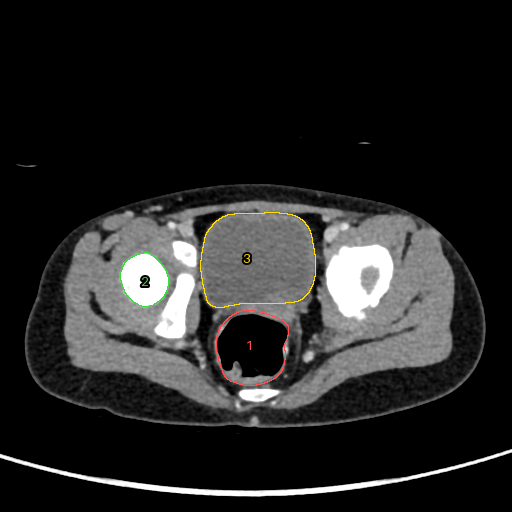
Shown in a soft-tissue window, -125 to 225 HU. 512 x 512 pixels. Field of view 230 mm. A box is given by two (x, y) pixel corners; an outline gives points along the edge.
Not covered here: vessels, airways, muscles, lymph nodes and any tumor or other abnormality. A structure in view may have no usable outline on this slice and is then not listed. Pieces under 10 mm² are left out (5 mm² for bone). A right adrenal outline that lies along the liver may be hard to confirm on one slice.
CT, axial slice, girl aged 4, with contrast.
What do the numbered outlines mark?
1: rectum
2: right femoral head
3: urinary bladder
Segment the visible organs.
Urinary bladder: outline (264, 212) (292, 214) (308, 226) (315, 254) (315, 276) (309, 292) (294, 302) (210, 305) (200, 271) (206, 232) (216, 220) (227, 214); 19.5 cm²
Rectum: outline (241, 310) (264, 312) (288, 325) (283, 368) (275, 378) (267, 382) (256, 385) (239, 384) (227, 379) (220, 367) (216, 352) (218, 330) (229, 316); 9.1 cm²
Right femoral head: (120, 252)-(168, 306); 4.1 cm²
Other bones: outline (181, 274) (188, 274) (193, 279) (193, 288) (185, 309) (185, 329) (180, 337) (165, 337) (158, 334) (155, 330) (162, 320) (162, 313) (176, 287) (177, 279); (173, 242)-(195, 266); (240, 389)-(277, 400); outline (371, 245) (381, 246) (389, 254) (392, 273) (388, 287) (376, 305) (368, 305) (361, 310) (363, 314) (361, 318) (344, 315) (328, 289) (326, 271) (331, 259) (342, 247)
Skin surface: outline (237, 183) (283, 184) (368, 198) (403, 208) (435, 227) (465, 262) (483, 306) (483, 348) (467, 379) (425, 408) (384, 420) (331, 429) (148, 425) (72, 405) (45, 391) (32, 376) (26, 361) (25, 330) (43, 270) (61, 241) (87, 220) (131, 202) (189, 188)